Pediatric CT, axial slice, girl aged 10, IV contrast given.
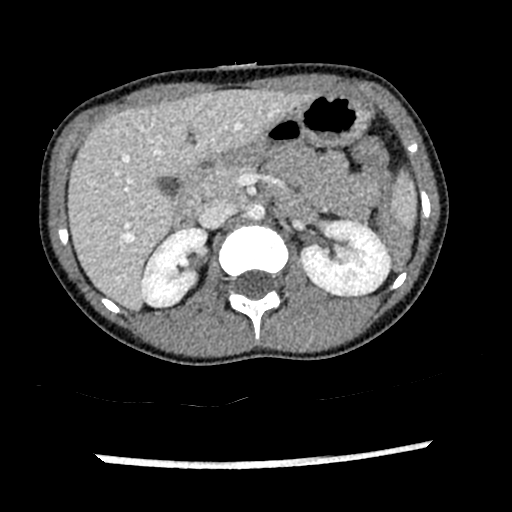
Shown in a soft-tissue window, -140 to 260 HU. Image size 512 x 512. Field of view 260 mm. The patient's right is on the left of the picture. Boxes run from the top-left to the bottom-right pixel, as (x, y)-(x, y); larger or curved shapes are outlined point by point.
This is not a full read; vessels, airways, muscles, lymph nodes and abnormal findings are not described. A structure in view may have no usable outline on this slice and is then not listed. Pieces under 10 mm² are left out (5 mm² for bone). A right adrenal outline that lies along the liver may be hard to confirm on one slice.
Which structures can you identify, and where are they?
- Liver: outline (232, 89) (295, 91) (312, 95) (280, 115) (253, 141) (200, 161) (181, 179) (170, 173) (163, 173) (157, 178) (157, 189) (172, 201) (171, 221) (143, 263) (139, 280) (141, 306) (136, 311) (130, 309) (107, 296) (92, 282) (76, 254) (68, 216) (69, 181) (76, 154) (90, 131) (115, 114)
- Right kidney: outline (185, 228) (201, 228) (207, 233) (205, 242) (198, 250) (184, 255) (177, 262) (179, 268) (194, 270) (197, 273) (197, 281) (176, 303) (166, 307) (152, 306) (144, 300) (141, 292) (145, 267) (152, 254) (165, 239)
- Gallbladder: (157, 175)-(178, 195)
- Duodenum: outline (216, 156) (220, 157) (221, 165) (204, 173) (191, 182) (185, 189) (183, 197) (183, 213) (187, 217) (194, 219) (195, 223) (192, 226) (181, 227) (175, 230) (173, 229) (173, 218) (175, 210) (174, 199) (180, 193) (180, 181) (184, 180) (199, 164); (276, 196)-(317, 223)
- Pancreas: outline (225, 166) (245, 166) (258, 169) (255, 171) (244, 171) (236, 178) (236, 181) (242, 186) (245, 192) (246, 196) (244, 200) (236, 202) (215, 201) (208, 205) (199, 216) (193, 217) (188, 215) (185, 212) (185, 200) (189, 187) (206, 174)
- Stomach: outline (319, 94) (352, 98) (368, 107) (371, 120) (355, 142) (331, 147) (295, 142) (282, 146) (255, 165) (223, 162) (223, 153) (255, 142) (277, 120)
- Vertebral canal: (241, 272)-(266, 296)
- Small bowel: (258, 181)-(285, 198); outline (300, 144) (314, 149) (343, 151) (349, 171) (363, 173) (375, 183) (378, 201) (367, 221) (355, 220) (337, 211) (318, 211) (304, 198) (292, 193) (281, 179) (261, 172) (263, 164) (280, 150)
- Left kidney: outline (325, 219) (346, 219) (359, 223) (370, 229) (383, 243) (390, 267) (383, 281) (373, 291) (355, 296) (338, 295) (318, 287) (307, 276) (301, 261) (302, 250) (309, 245) (328, 249) (334, 247) (335, 243) (324, 236) (318, 226)
- Large bowel: outline (369, 135) (379, 136) (388, 152) (388, 167) (392, 172) (389, 213) (401, 228) (412, 232) (412, 254) (405, 268) (399, 272) (394, 271) (392, 256) (384, 240) (375, 229) (375, 223) (381, 208) (380, 187) (371, 175) (363, 171) (363, 165) (353, 160) (350, 154) (351, 148)
- Spleen: (391, 166)-(417, 229)
- Bone: (58, 229)-(67, 243); (102, 299)-(119, 312); outline (243, 226) (269, 228) (281, 238) (287, 250) (287, 260) (281, 269) (272, 273) (254, 268) (235, 276) (223, 269) (219, 261) (219, 252) (222, 245) (231, 233); outline (272, 291) (275, 292) (280, 301) (277, 306) (267, 309) (261, 315) (259, 325) (259, 336) (256, 338) (256, 333) (251, 318) (247, 314) (233, 308) (229, 298) (233, 293) (242, 295) (251, 300) (258, 300); (392, 273)-(406, 288); (410, 146)-(415, 151); (421, 192)-(430, 216)
- Body surface (skin): outline (303, 62) (349, 65) (379, 75) (405, 98) (429, 135) (445, 180) (448, 214) (439, 255) (418, 297) (396, 322) (378, 336) (350, 351) (321, 359) (260, 357) (213, 365) (189, 365) (148, 355) (109, 335) (66, 292) (46, 257) (41, 240) (41, 168) (48, 143) (59, 124) (86, 100) (152, 74) (230, 64)